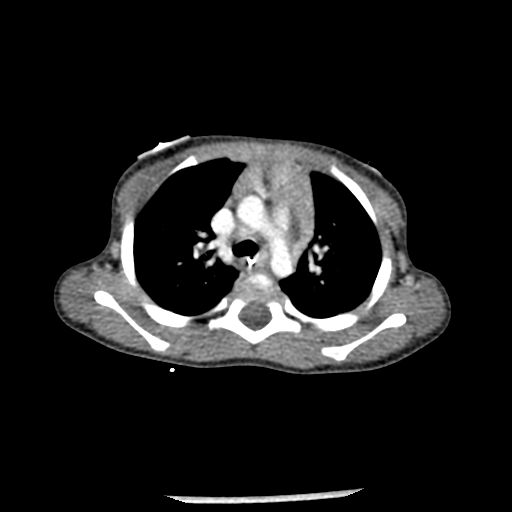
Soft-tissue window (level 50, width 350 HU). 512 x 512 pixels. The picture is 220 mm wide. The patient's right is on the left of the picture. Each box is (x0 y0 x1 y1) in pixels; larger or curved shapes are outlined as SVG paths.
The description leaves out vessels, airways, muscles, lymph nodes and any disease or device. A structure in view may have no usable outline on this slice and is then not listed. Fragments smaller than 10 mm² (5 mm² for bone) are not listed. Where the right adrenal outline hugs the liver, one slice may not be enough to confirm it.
CT, axial slice, boy, younger than 2 years, IV contrast given.
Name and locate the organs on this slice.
[{"structure": "right lung", "location": ["outline M222 159L238 164L240 169L224 201L210 216L209 229L195 231L191 257L205 270L219 262L233 269L235 277L228 290L213 305L195 313H182L158 302L141 283L135 261L136 225L145 207L173 175Z"]},
{"structure": "thymus", "location": ["outline M260 162L290 164L307 174L313 211V231L310 234L302 232L294 208L281 197L264 191H253L236 199L233 198L232 191L240 175L250 164Z"]},
{"structure": "esophagus", "location": ["(239 253 267 271)"]},
{"structure": "spinal canal", "location": ["(240 302 269 329)"]},
{"structure": "left lung", "location": ["outline M316 174L340 184L356 199L375 230L380 250L377 272L366 296L350 309L326 317H315L301 311L281 285L302 261L315 277L323 271L322 261L330 247L315 231L312 180Z"]},
{"structure": "bones", "location": ["outline M100 290L108 293L122 310L143 330L160 340L166 342L168 344L167 347L163 350L153 348L150 343L119 312L111 307L102 305L97 302L94 297V294Z", "(121 223 134 284)", "outline M145 304L156 306L163 310L186 317L188 319L182 326L179 327L161 324L148 313Z", "(176 156 196 169)", "outline M236 299H239L244 303L237 314V318L247 328L253 331H257L265 327L272 319V314L268 305L271 302L278 303L283 314L288 319L296 322L299 325V330L296 332L288 330L277 331L253 343L230 329L224 327L211 328L209 326L210 322L212 320L222 318L228 312L232 302Z", "(215 298 227 310)", "outline M287 299L298 312L310 319H326L344 314L353 315L356 317V319L351 325L347 327L338 330H325L312 321H304L299 317L288 312L285 309V301Z", "outline M395 313L403 314L405 317V321L401 325L381 329L371 337L359 343L349 351L343 359L338 360L332 356L325 355L322 352L323 348L344 346L366 336L387 318Z", "outline M333 167L352 180L360 188L372 207L375 220L371 217L364 206L350 189L333 173Z", "(369 258 391 306)"]},
{"structure": "skin surface", "location": ["outline M212 134L285 138L322 144L344 152L382 174L397 191L405 208L407 244L411 255L443 287L447 296L449 315L442 331L424 347L383 367L306 375L262 367L176 365L117 351L73 329L56 308V286L67 270L92 256L104 244L110 228L112 198L120 177L139 156L155 146L186 136Z"]}]